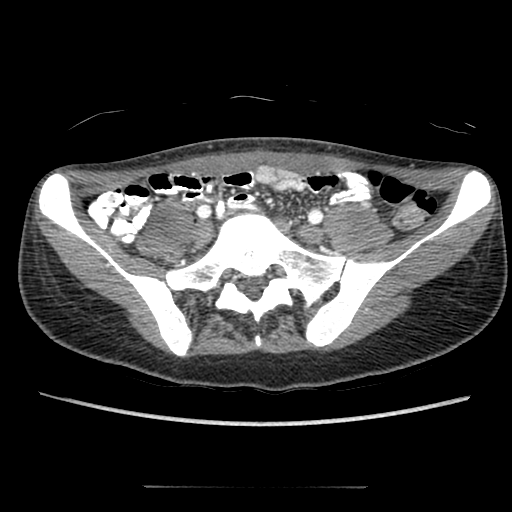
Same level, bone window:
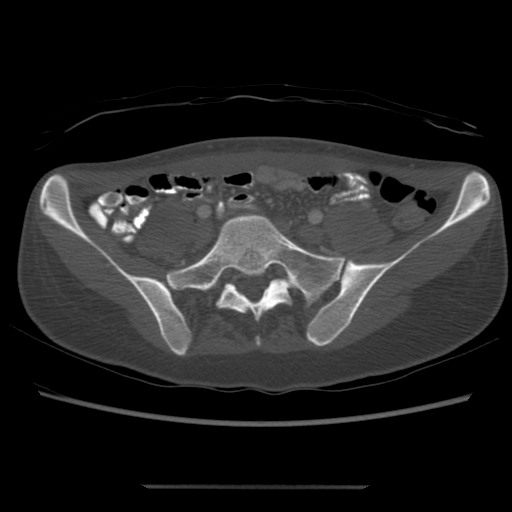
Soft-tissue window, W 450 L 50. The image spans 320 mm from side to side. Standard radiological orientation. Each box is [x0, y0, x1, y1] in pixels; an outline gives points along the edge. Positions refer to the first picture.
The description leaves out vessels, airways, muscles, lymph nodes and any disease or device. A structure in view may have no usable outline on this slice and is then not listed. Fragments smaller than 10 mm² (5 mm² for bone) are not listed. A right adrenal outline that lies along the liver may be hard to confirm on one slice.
Axial CT image, female aged 15, with intravenous and oral contrast.
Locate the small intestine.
Outline 260,165 277,166 304,175 356,173 368,182 373,196 370,199 330,204 330,191 271,190 256,185 252,193 259,203 258,208 236,211 219,223 208,202 190,206 175,197 158,193 146,180 148,175 157,172 224,175 250,171.
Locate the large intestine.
Outline 134,181 139,181 151,189 156,195 156,200 135,242 132,245 127,245 116,241 98,227 89,218 86,206 100,193 112,192; outline 364,169 396,176 436,195 441,200 441,205 437,212 422,226 412,231 398,232 392,228 388,220 395,208 377,198 377,189 368,180.
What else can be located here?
Bones: outline 471,172 478,172 486,179 489,185 487,203 416,246 388,269 367,293 347,327 324,345 312,343 306,331 317,312 338,294 340,285 336,281 311,303 293,287 289,290 289,303 280,303 258,318 250,311 239,312 217,305 227,283 233,284 248,299 258,300 273,279 286,274 280,265 274,263 259,275 247,275 227,268 208,289 174,289 171,292 173,302 191,334 187,349 179,355 165,342 147,304 125,277 93,245 57,224 40,208 42,186 51,176 61,175 67,182 73,213 92,241 123,271 163,281 170,271 202,258 215,243 222,225 243,214 264,216 288,239 315,254 342,256 359,263 393,261 442,225 454,207 464,178
Skin surface: outline 248,136 323,140 396,156 459,162 485,172 499,194 511,268 507,288 492,319 462,345 419,365 326,387 283,392 193,387 163,381 75,353 54,342 41,330 29,315 20,295 18,256 28,202 37,184 48,173 71,164 123,160 205,140